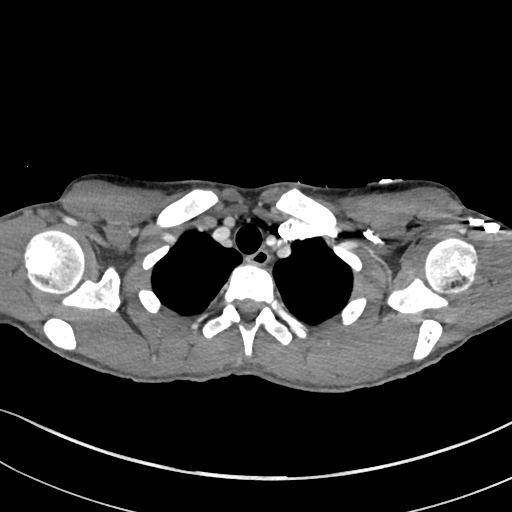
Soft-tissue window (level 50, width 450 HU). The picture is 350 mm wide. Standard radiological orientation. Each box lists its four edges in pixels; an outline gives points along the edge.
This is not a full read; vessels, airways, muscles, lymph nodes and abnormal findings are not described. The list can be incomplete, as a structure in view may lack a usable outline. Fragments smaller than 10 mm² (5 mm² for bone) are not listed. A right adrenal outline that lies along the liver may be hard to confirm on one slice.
Axial CT image, 16-year-old boy, contrast given.
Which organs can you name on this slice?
Right lung, spinal canal, esophagus and left lung.
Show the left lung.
Outline (309, 238) (320, 238) (349, 267) (352, 278) (351, 290) (345, 304) (330, 317) (315, 324) (303, 321) (290, 311) (282, 299) (273, 274) (274, 265) (292, 253) (292, 244) (297, 240).
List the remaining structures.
Right lung: outline (192, 231) (206, 234) (224, 248) (232, 248) (241, 261) (229, 272) (224, 283) (202, 311) (183, 315) (165, 305) (154, 292) (152, 273) (156, 264) (180, 237)
Spinal canal: outline (242, 299) (253, 299) (257, 302) (258, 311) (254, 317) (245, 318) (240, 315) (237, 304)
Esophagus: outline (262, 248) (265, 248) (270, 253) (271, 259) (268, 264) (262, 266) (246, 262) (246, 256) (251, 255)
Bones: outline (47, 231) (59, 231) (67, 234) (76, 241) (83, 253) (81, 276) (71, 289) (64, 292) (44, 291) (37, 287) (28, 276) (25, 257) (28, 245) (36, 235); outline (52, 318) (60, 319) (66, 322) (71, 327) (76, 342) (74, 348) (67, 349) (60, 347) (56, 345) (47, 336) (44, 331) (44, 326) (46, 322); outline (109, 268) (112, 268) (119, 278) (119, 304) (114, 311) (104, 307) (80, 308) (76, 306) (65, 305) (63, 303) (63, 300) (76, 291) (85, 281) (89, 280) (94, 283) (99, 282); outline (142, 290) (149, 290) (155, 295) (159, 301) (159, 307) (155, 312) (149, 311) (141, 302) (139, 293); outline (166, 245) (169, 247) (167, 251) (150, 267) (145, 269) (142, 265) (145, 257) (148, 254); outline (194, 190) (210, 191) (217, 197) (217, 200) (215, 203) (201, 213) (177, 225) (163, 227) (158, 224) (158, 217) (166, 207); outline (246, 265) (255, 266) (269, 274) (272, 283) (273, 299) (278, 307) (275, 309) (270, 303) (264, 300) (256, 301) (249, 297) (243, 299) (234, 298) (229, 303) (235, 308) (239, 320) (232, 321) (226, 328) (207, 338) (203, 334) (203, 328) (211, 320) (222, 315) (225, 307) (229, 303) (225, 298) (225, 294) (230, 285) (232, 274) (238, 267); outline (265, 307) (268, 307) (276, 321) (286, 328) (291, 335) (291, 339) (287, 344) (283, 344) (266, 329) (263, 323) (260, 323) (253, 337) (251, 353) (247, 355) (244, 348) (240, 326) (242, 326) (248, 331) (253, 328) (256, 324) (256, 318); outline (293, 189) (296, 189) (305, 196) (327, 208) (335, 218) (335, 226) (326, 225) (309, 219) (291, 219) (294, 217) (291, 214) (280, 210) (276, 206) (277, 202) (285, 193); outline (280, 309) (301, 325) (305, 333) (304, 337) (300, 337) (290, 324) (282, 317) (278, 311); outline (338, 246) (354, 254) (359, 259) (361, 262) (361, 268) (359, 270) (354, 269) (334, 251) (334, 248); outline (359, 298) (365, 299) (365, 305) (361, 313) (350, 324) (345, 324) (342, 318) (343, 310) (351, 301); outline (450, 238) (465, 242) (474, 250) (475, 257) (472, 262) (475, 264) (475, 270) (472, 284) (468, 288) (452, 294) (439, 293) (438, 295) (447, 304) (438, 308) (425, 308) (415, 313) (403, 313) (394, 309) (388, 303) (391, 294) (406, 288) (416, 278) (433, 293) (437, 293) (426, 277) (426, 260) (430, 251) (437, 244); outline (428, 319) (436, 321) (441, 326) (442, 332) (430, 351) (422, 358) (415, 359) (413, 357) (413, 354) (419, 335) (419, 329) (423, 321)
Skin surface: outline (90, 174) (113, 174) (154, 181) (206, 180) (244, 188) (282, 182) (330, 188) (352, 188) (387, 179) (435, 182) (452, 191) (469, 208) (510, 226) (511, 320) (472, 337) (410, 375) (344, 392) (295, 389) (252, 375) (148, 383) (97, 371) (54, 353) (18, 329) (0, 322) (1, 215) (49, 202) (74, 180)